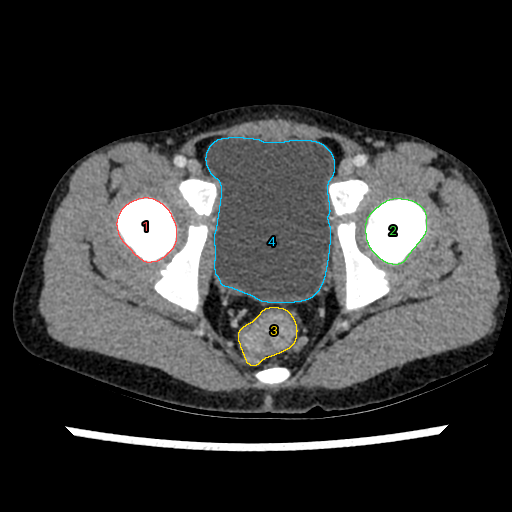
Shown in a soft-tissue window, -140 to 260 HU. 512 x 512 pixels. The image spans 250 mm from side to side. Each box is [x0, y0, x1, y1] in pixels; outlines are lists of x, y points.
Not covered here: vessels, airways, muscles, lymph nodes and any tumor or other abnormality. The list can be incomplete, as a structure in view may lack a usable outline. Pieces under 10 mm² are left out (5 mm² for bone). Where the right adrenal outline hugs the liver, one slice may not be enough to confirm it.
Axial CT image, boy aged 8, with intravenous contrast.
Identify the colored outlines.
1: right femoral head
2: left femoral head
3: rectum
4: urinary bladder
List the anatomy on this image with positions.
The right femoral head is at outline 143,197 153,198 162,203 171,213 176,225 176,241 173,248 157,261 146,262 140,259 122,241 117,230 116,222 121,209 129,202; about 7.1 cm² on this slice. The urinary bladder is at outline 228,137 264,142 311,140 323,144 331,152 334,172 327,185 329,253 323,282 312,297 294,302 261,301 222,285 215,274 214,233 221,186 210,173 205,157 214,141; about 42.8 cm² on this slice. Rectum: [238, 307, 297, 365]; about 5.8 cm² on this slice. Left femoral head at outline 393,198 412,200 419,204 426,214 425,234 406,259 398,264 387,263 380,259 369,247 365,233 365,223 369,214 381,203; about 7.5 cm² on this slice. Other bones at outline 191,225 204,225 207,228 206,240 198,264 198,303 194,311 171,302 154,287 162,278 161,270 166,268 172,258 186,244 188,230; [179, 179, 216, 215]; [256, 367, 289, 383]; [329, 179, 368, 215]; outline 351,222 355,225 354,237 357,248 378,269 385,273 384,278 387,281 389,289 380,297 365,305 348,309 346,307 345,260 337,232 340,224. Outer skin contour: outline 261,104 312,108 364,126 415,136 450,153 474,172 510,237 511,248 510,301 489,353 467,369 394,399 355,409 297,414 225,413 165,403 91,379 32,354 16,333 14,298 46,204 65,172 85,155 115,140 172,128 230,108.